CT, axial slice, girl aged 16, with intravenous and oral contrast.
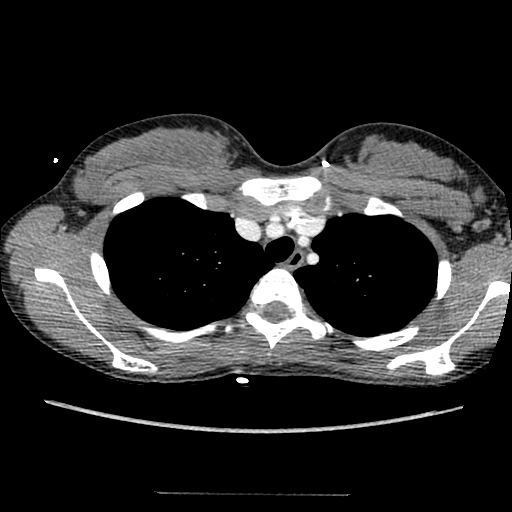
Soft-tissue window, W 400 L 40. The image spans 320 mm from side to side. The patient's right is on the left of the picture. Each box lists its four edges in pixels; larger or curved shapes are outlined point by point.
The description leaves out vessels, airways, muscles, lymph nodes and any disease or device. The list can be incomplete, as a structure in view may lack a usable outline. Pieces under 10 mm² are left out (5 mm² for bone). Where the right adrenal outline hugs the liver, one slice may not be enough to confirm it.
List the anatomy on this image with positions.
| Structure | Location |
|---|---|
| Right breast | outline (174, 114) (206, 116) (233, 128) (243, 140) (242, 162) (229, 171) (208, 174) (135, 165) (108, 175) (95, 199) (84, 201) (70, 194) (67, 180) (72, 164) (94, 141) (122, 126) |
| Right lung | outline (158, 198) (177, 198) (200, 210) (226, 214) (233, 221) (233, 229) (239, 237) (261, 247) (271, 266) (257, 278) (247, 298) (234, 313) (189, 329) (173, 329) (142, 318) (115, 291) (104, 256) (108, 230) (117, 216) |
| Spinal canal | left=262, top=302, right=288, bottom=321 |
| Esophagus | left=285, top=251, right=304, bottom=270 |
| Left lung | outline (348, 214) (398, 218) (421, 233) (435, 253) (437, 274) (433, 292) (422, 309) (398, 329) (357, 335) (334, 326) (314, 308) (306, 290) (294, 276) (298, 269) (315, 266) (320, 261) (312, 243) (328, 222) |
| Left breast | outline (377, 122) (417, 128) (457, 148) (487, 176) (492, 186) (491, 199) (484, 205) (477, 205) (466, 192) (438, 181) (379, 177) (346, 169) (329, 159) (327, 145) (332, 139) (356, 126) |
| Bones | outline (36, 268) (52, 269) (60, 275) (78, 311) (107, 342) (109, 342) (116, 349) (126, 355) (149, 362) (156, 369) (152, 370) (151, 368) (147, 368) (144, 371) (133, 371) (114, 366) (112, 364) (113, 352) (108, 345) (90, 330) (77, 316) (68, 300) (67, 294) (60, 286) (53, 282) (39, 281) (36, 278) (34, 273); left=91, top=253, right=109, bottom=293; outline (137, 192) (140, 192) (143, 196) (141, 202) (122, 211) (114, 212) (114, 207) (119, 201); outline (209, 325) (212, 325) (214, 327) (213, 329) (207, 330) (185, 341) (180, 342) (173, 342) (161, 339) (146, 329) (153, 328) (163, 330) (166, 332) (183, 333) (198, 330); left=184, top=194, right=206, bottom=208; left=241, top=176, right=320, bottom=205; outline (275, 269) (285, 270) (296, 284) (301, 298) (302, 311) (306, 317) (319, 322) (325, 328) (325, 333) (322, 336) (314, 338) (307, 328) (298, 326) (281, 337) (273, 347) (270, 347) (266, 337) (248, 322) (246, 315) (251, 312) (274, 324) (295, 316) (296, 312) (279, 299) (264, 304) (255, 304) (252, 300) (254, 290) (262, 278); left=326, top=324, right=332, bottom=331; outline (410, 327) (416, 327) (416, 333) (407, 341) (390, 348) (380, 350) (365, 349) (355, 343) (357, 340) (362, 341) (382, 335) (392, 334); outline (370, 198) (376, 198) (385, 204) (393, 206) (400, 212) (400, 215) (390, 212) (375, 214) (366, 213) (364, 211) (368, 205); outline (494, 281) (502, 281) (507, 283) (509, 285) (509, 291) (506, 294) (500, 294) (489, 299) (478, 312) (477, 317) (469, 327) (457, 336) (450, 344) (448, 355) (450, 361) (454, 365) (452, 369) (437, 374) (427, 373) (426, 363) (419, 359) (403, 363) (394, 368) (389, 368) (387, 366) (399, 355) (422, 352) (427, 349) (431, 349) (441, 345) (455, 335) (473, 317) (485, 297) (489, 285); left=437, top=261, right=451, bottom=299 |
| Skin surface | outline (177, 113) (202, 114) (225, 122) (262, 157) (277, 164) (299, 162) (340, 133) (375, 122) (404, 124) (425, 130) (466, 154) (498, 187) (510, 214) (510, 299) (497, 339) (483, 367) (464, 379) (435, 387) (373, 387) (330, 377) (302, 375) (227, 376) (176, 385) (137, 384) (87, 369) (38, 340) (20, 322) (1, 294) (1, 227) (51, 189) (77, 156) (102, 134) (137, 120) |